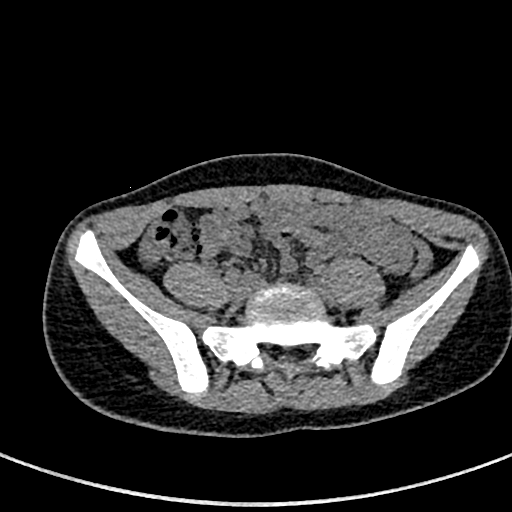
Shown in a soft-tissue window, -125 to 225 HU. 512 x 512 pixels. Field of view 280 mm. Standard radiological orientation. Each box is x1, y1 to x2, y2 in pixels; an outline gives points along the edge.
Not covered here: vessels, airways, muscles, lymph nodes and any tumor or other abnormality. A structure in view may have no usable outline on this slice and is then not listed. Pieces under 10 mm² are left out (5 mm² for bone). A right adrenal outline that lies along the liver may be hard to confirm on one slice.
Axial CT image, girl, 13 years old.
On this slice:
- Large intestine: outline [171, 206, 179, 207, 188, 216, 199, 222, 202, 254, 191, 260, 165, 259, 147, 270, 142, 266, 139, 258, 140, 240, 152, 220, 161, 211]; outline [413, 236, 416, 236, 423, 240, 431, 249, 434, 257, 433, 267, 425, 276, 420, 279, 411, 279, 409, 277, 410, 273, 419, 259, 418, 252, 412, 243]
- Small intestine: outline [258, 199, 279, 203, 349, 205, 385, 214, 411, 232, 411, 267, 405, 274, 395, 275, 362, 255, 350, 253, 334, 254, 309, 267, 306, 262, 309, 251, 293, 239, 291, 250, 298, 267, 280, 274, 279, 251, 266, 241, 257, 239, 252, 243, 249, 255, 224, 250, 209, 259, 225, 261, 238, 258, 242, 272, 260, 275, 266, 283, 247, 288, 227, 281, 206, 263, 209, 259, 204, 250, 200, 216, 212, 210, 247, 206]
- Skeleton: outline [87, 231, 93, 234, 110, 271, 130, 294, 151, 310, 188, 327, 195, 338, 199, 356, 205, 367, 207, 375, 205, 389, 200, 392, 182, 389, 173, 358, 162, 337, 108, 281, 75, 258, 80, 238]; outline [316, 320, 337, 328, 368, 325, 375, 338, 358, 357, 344, 357, 339, 363, 330, 363, 327, 367, 316, 363, 320, 358, 318, 356, 314, 359, 321, 345, 318, 342, 289, 345, 259, 341, 255, 345, 262, 365, 253, 367, 250, 360, 238, 365, 232, 359, 221, 359, 202, 337, 209, 327, 245, 328, 256, 322, 269, 326, 273, 323, 290, 324]; outline [468, 246, 471, 246, 476, 253, 477, 266, 449, 293, 417, 331, 406, 353, 400, 374, 386, 383, 375, 382, 372, 378, 372, 371, 388, 325, 428, 300, 455, 271]
- Outer skin contour: outline [248, 153, 293, 153, 319, 158, 408, 192, 459, 204, 480, 215, 492, 227, 510, 257, 510, 351, 486, 378, 457, 395, 410, 413, 341, 429, 299, 431, 248, 439, 184, 435, 124, 423, 81, 402, 57, 374, 46, 349, 42, 327, 46, 277, 56, 243, 65, 227, 92, 204, 199, 162]